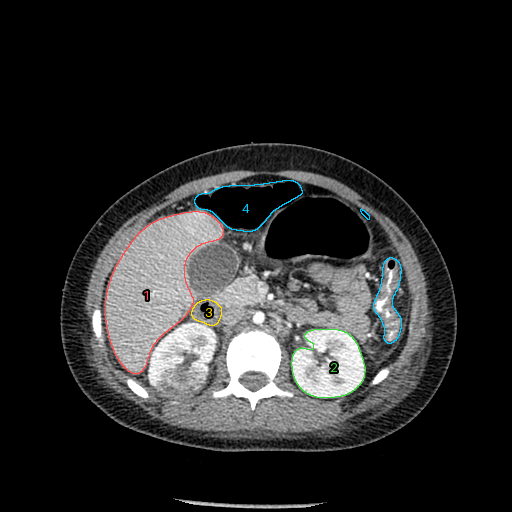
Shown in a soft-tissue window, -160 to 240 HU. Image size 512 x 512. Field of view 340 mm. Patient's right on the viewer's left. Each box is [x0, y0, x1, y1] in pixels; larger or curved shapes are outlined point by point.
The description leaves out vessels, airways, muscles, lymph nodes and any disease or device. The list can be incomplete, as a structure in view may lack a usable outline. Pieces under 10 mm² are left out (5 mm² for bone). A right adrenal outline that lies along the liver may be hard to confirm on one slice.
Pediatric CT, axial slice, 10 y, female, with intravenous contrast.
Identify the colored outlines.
1: liver
2: left kidney
3: duodenum
4: large intestine
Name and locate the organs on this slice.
[{"structure": "liver", "location": ["outline 191,211 205,212 214,217 223,234 219,239 197,246 187,257 184,276 193,303 186,315 153,345 142,371 132,373 116,357 106,327 105,299 111,275 126,248 142,229 160,218"]},
{"structure": "right kidney", "location": ["outline 187,323 201,324 215,333 215,352 208,367 206,381 200,391 190,397 174,398 165,395 152,385 148,378 148,367 153,351 164,337"]},
{"structure": "gallbladder", "location": ["[187, 242, 238, 297]"]},
{"structure": "duodenum", "location": ["[191, 299, 221, 325]"]},
{"structure": "large intestine", "location": ["outline 282,180 297,182 302,193 274,210 257,229 252,231 231,229 211,211 200,209 194,203 198,194 208,193 222,186 253,185", "[360, 208, 369, 219]", "[373, 257, 401, 343]"]},
{"structure": "pancreas", "location": ["[215, 276, 267, 305]"]},
{"structure": "spinal canal", "location": ["[240, 371, 267, 390]"]},
{"structure": "stomach", "location": ["outline 311,194 339,198 363,217 372,237 372,247 366,257 350,261 306,256 271,263 261,256 260,240 273,215 294,200"]},
{"structure": "small intestine", "location": ["outline 313,262 325,263 334,268 360,267 362,269 371,299 367,314 370,322 369,334 365,341 362,342 352,332 342,327 308,325 289,317 286,308 295,306 299,302 308,304 319,311 334,308 336,295 330,285 315,281 307,273 308,266"]},
{"structure": "left kidney", "location": ["outline 313,329 342,330 352,336 357,343 365,371 361,383 351,392 335,397 316,397 303,391 296,383 292,373 292,355 298,348 313,347 313,344 304,337 307,331"]},
{"structure": "bones", "location": ["[92, 310, 101, 336]", "[128, 380, 147, 397]", "outline 256,330 264,332 279,345 281,357 278,369 272,378 262,371 247,370 237,380 251,392 272,383 291,395 274,394 260,398 253,408 246,397 238,397 233,393 215,397 214,393 226,388 231,379 226,362 230,343 239,334", "[373, 370, 387, 383]"]},
{"structure": "skin surface", "location": ["outline 259,142 299,144 326,150 376,175 417,214 437,245 449,272 457,327 445,375 431,399 415,417 372,443 337,451 213,451 171,443 129,429 109,417 81,390 66,361 60,334 64,282 79,245 100,216 129,190 169,166 211,150"]}]